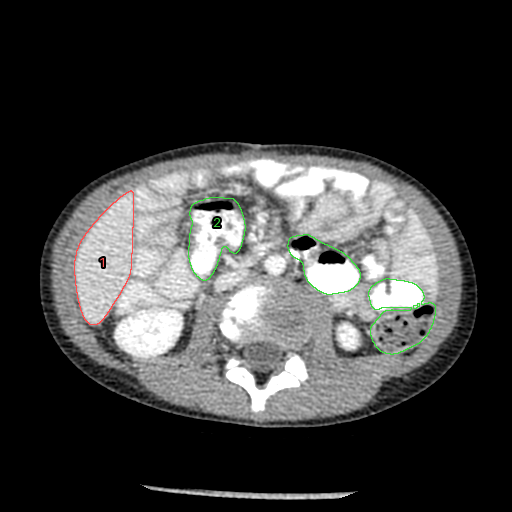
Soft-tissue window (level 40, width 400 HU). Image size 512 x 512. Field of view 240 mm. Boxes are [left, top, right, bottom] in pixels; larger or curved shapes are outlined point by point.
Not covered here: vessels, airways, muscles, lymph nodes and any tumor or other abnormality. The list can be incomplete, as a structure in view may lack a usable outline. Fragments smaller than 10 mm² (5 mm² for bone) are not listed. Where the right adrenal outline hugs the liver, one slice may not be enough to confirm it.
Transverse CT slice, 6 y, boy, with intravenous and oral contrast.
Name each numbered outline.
1: liver
2: large bowel
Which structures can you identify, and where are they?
Vertebral canal: [243, 340, 280, 373]
Liver: outline 130,190 133,192 130,274 104,318 97,324 89,324 82,315 77,298 74,275 76,250 98,217
Small bowel: outline 257,157 340,168 375,178 392,187 427,230 437,261 437,297 430,297 416,280 389,273 374,279 365,290 367,303 376,313 372,319 340,309 330,298 347,294 361,284 363,275 359,261 368,251 371,240 384,230 384,222 380,221 342,245 320,239 309,231 297,231 288,219 286,204 248,173 223,177 214,185 198,189 183,199 179,248 199,290 193,305 183,310 168,304 151,304 115,316 114,308 133,273 137,185 172,172
Large bowel: outline 209,197 233,198 241,209 245,230 239,250 233,253 224,246 213,273 208,279 202,280 193,272 188,258 189,233 192,224 189,211 193,203; outline 303,234 308,234 347,255 359,269 360,278 358,283 348,291 332,294 323,293 313,287 304,275 302,263 290,254 287,247 290,237; outline 385,278 416,284 424,295 421,303 431,302 435,305 433,323 427,335 419,343 393,354 382,352 375,346 370,335 370,327 385,310 411,308 374,309 371,306 368,291 372,285
Right kidney: outline 154,307 175,309 183,315 180,335 176,342 159,356 149,359 134,357 118,345 114,337 114,328 126,316
Left kidney: [334, 320, 361, 351]
Bone: outline 257,286 263,287 265,289 265,292 262,295 258,296 259,298 261,298 261,302 257,308 257,315 252,318 258,325 254,322 248,323 245,320 243,321 243,323 238,323 236,325 241,330 240,334 237,339 231,339 222,332 220,327 220,324 223,321 223,311 229,306 228,302 235,294 249,291; outline 294,355 299,357 303,362 307,377 301,381 297,387 279,389 271,394 266,398 264,408 262,410 254,411 252,409 252,398 249,393 242,386 226,377 226,373 228,371 226,366 228,362 231,359 237,360 239,362 237,366 244,368 253,377 254,385 259,390 262,390 267,386 273,376 277,376 285,370 286,362
Body surface (skin): outline 218,141 310,144 360,152 409,174 443,204 469,250 477,303 469,338 458,358 439,379 409,399 355,421 314,428 262,428 193,419 143,405 94,381 65,355 46,323 39,287 44,244 62,209 88,183 120,166 166,150